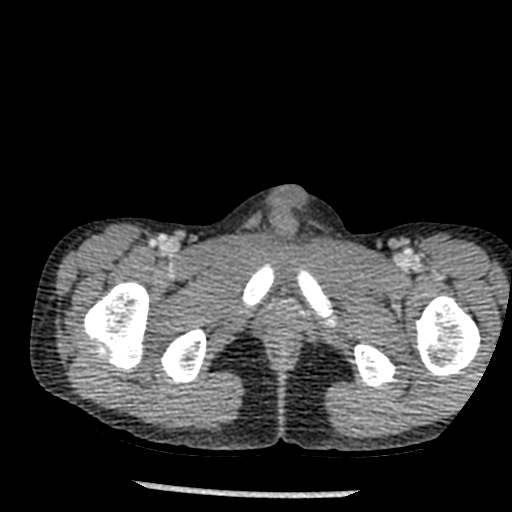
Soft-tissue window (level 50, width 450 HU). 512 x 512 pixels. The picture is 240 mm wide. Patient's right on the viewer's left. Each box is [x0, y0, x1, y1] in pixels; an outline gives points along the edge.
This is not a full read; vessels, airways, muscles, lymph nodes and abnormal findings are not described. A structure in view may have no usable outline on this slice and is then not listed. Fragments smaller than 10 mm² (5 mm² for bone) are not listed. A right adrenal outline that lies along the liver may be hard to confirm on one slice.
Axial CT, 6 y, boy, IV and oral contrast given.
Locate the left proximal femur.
Outline 441,296 450,298 475,323 479,331 479,345 474,355 461,369 450,374 438,374 432,371 424,363 417,341 418,317 436,298.
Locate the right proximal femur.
Outline 128,281 135,281 145,287 149,303 141,358 135,366 121,368 110,365 93,350 86,338 84,320 90,309 115,286.
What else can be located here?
Other bones: outline 196,329 201,330 205,335 206,345 202,363 196,376 192,380 187,382 175,382 163,368 161,359 172,342 180,336; outline 266,265 268,265 272,270 273,280 271,285 259,301 253,305 248,305 243,299 246,285 252,276; outline 301,271 307,272 320,287 321,291 329,302 329,308 332,311 328,316 323,317 318,314 303,294 298,282 298,276; outline 359,344 368,345 376,349 388,359 394,366 394,373 392,375 392,378 395,381 383,382 376,387 368,385 362,380 363,379 360,375 358,366 355,362 356,357 354,355 354,348
Skin surface: outline 279,185 294,185 310,192 332,208 348,226 361,232 415,222 438,222 476,227 510,244 510,303 495,345 473,390 436,435 415,445 363,452 320,451 283,444 254,450 198,450 145,441 111,428 43,387 30,359 32,312 44,266 53,249 68,233 84,224 110,218 149,218 187,224 211,222 251,196